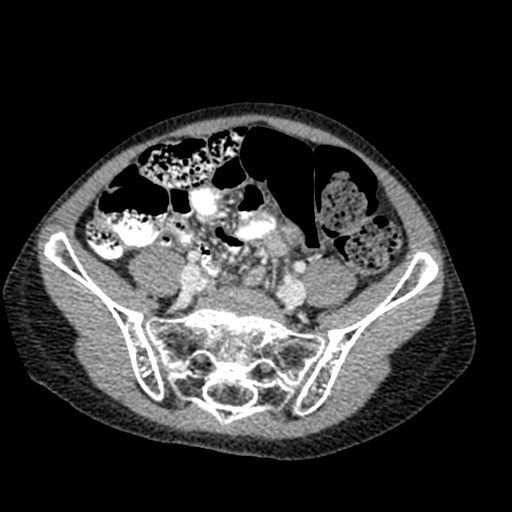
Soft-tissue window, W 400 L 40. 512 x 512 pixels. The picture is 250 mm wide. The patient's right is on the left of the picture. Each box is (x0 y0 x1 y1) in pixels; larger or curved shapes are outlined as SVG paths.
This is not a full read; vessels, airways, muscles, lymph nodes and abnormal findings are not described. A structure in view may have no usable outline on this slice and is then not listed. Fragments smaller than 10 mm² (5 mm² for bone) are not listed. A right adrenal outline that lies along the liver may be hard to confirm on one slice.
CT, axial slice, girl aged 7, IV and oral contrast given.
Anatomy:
| Organ or tissue | Where |
|---|---|
| Large bowel | outline M252 124L269 126L313 143L344 146L358 155L378 178L401 220L407 239L402 256L376 275L358 273L330 248L308 245L300 227L282 211L271 192L258 179L228 188L213 184L190 188L187 191L190 211H166L155 221L156 233L152 240L129 246L116 258L97 254L84 241L82 226L90 205L106 183L142 150L171 138Z; area 60.6 cm² |
| Small bowel | outline M251 182H257L264 188L276 210L298 232L306 246L302 304L289 308L255 287L211 283L197 293L188 307L178 308L186 256L158 241L160 221L173 212L190 213L191 192L197 188L210 186L229 191Z; area 29.9 cm² |
| Bone | outline M58 233L64 234L90 280L112 301L142 315L143 335L157 364L163 387L160 398H154L140 384L133 369L122 331L102 299L46 255L47 243L52 236Z; outline M203 309L271 320L296 334L319 338L323 344L321 352L279 406L221 423L174 385L147 331L152 320L172 322Z with a hole M202 351L211 358L215 368L193 378L184 364L191 355Z with a hole M259 361L275 366L280 375L278 379L272 382L254 379L249 370Z with a hole M212 387L233 391L248 389L252 398L240 407L222 405L207 394Z; outline M419 252L428 254L434 261L437 266L435 276L418 292L373 319L348 350L323 401L310 411L297 412V401L302 389L324 356L329 342L328 333L331 330L351 326L371 313L395 289L414 256Z |
| Body surface (skin) | outline M236 102L281 103L318 112L348 127L376 149L407 179L437 222L471 309L475 329L473 355L465 370L446 390L395 428L359 445L322 457L275 460L231 455L153 441L104 425L78 411L34 379L19 351L1 298L2 283L31 230L65 189L89 167L126 139L158 122L185 112Z |